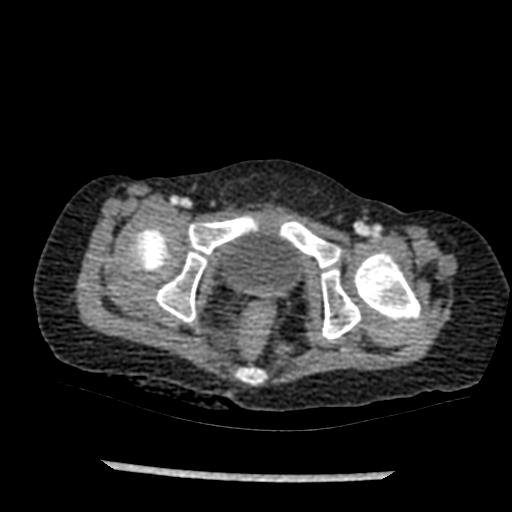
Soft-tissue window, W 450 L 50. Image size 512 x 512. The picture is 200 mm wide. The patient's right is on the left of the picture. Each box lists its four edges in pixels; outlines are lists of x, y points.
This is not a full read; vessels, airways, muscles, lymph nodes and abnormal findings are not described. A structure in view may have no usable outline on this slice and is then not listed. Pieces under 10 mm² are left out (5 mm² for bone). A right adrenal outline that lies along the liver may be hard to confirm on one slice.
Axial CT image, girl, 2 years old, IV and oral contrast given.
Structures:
[{"structure": "urinary bladder", "location": ["outline (250, 231) (280, 236) (298, 251) (303, 271) (293, 288) (276, 295) (262, 296) (236, 291) (224, 282) (216, 269) (213, 251)"], "area": "7.0 cm²"},
{"structure": "rectum", "location": ["outline (255, 301) (272, 303) (275, 306) (275, 316) (265, 349) (258, 357) (248, 359) (241, 354) (238, 348) (237, 326) (244, 309) (250, 303)"], "area": "2.7 cm²"},
{"structure": "right femoral head", "location": ["outline (145, 229) (157, 230) (167, 242) (167, 259) (163, 266) (156, 270) (143, 269) (139, 265) (134, 255) (134, 237) (139, 231)"], "area": "1.9 cm²"},
{"structure": "left proximal femur", "location": ["outline (380, 252) (386, 253) (392, 259) (418, 300) (420, 308) (416, 315) (401, 317) (388, 315) (370, 305) (358, 293) (354, 282) (358, 267) (367, 258)"], "area": "4.3 cm²"},
{"structure": "other bones", "location": ["outline (190, 252) (196, 253) (204, 258) (206, 263) (195, 287) (195, 316) (191, 321) (184, 321) (161, 306) (156, 299) (156, 296) (165, 285) (172, 282) (183, 272) (186, 259)", "outline (241, 217) (251, 218) (255, 224) (255, 229) (248, 229) (237, 236) (215, 246) (208, 254) (199, 249) (196, 249) (193, 246) (190, 239) (189, 229) (190, 226) (195, 222) (205, 220) (210, 223) (222, 222)", "left=236, top=368, right=265, bottom=383", "outline (287, 222) (297, 222) (327, 244) (338, 248) (340, 252) (337, 260) (328, 266) (321, 267) (318, 260) (313, 255) (305, 253) (292, 241) (280, 233) (281, 226)", "outline (334, 269) (339, 273) (337, 276) (339, 285) (350, 301) (357, 307) (360, 318) (352, 327) (343, 332) (339, 337) (330, 340) (322, 334) (325, 319) (322, 274)"]},
{"structure": "skin surface", "location": ["outline (246, 160) (285, 160) (301, 164) (369, 198) (409, 210) (443, 212) (472, 226) (510, 276) (506, 304) (510, 308) (479, 376) (455, 391) (427, 393) (359, 407) (254, 411) (236, 407) (223, 399) (125, 377) (95, 375) (60, 359) (47, 344) (38, 323) (34, 278) (48, 235) (68, 201) (86, 184) (106, 176) (166, 177) (212, 170)"]}]